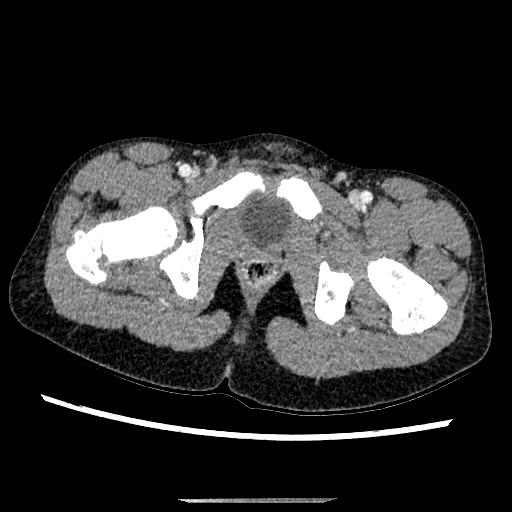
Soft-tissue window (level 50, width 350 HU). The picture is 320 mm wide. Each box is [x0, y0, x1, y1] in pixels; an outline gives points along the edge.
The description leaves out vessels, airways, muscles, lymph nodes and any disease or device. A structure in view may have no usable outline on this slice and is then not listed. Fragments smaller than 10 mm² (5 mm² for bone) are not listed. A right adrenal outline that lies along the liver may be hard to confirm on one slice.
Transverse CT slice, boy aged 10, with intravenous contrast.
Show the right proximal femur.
Outline 151,207 166,209 175,222 177,235 169,247 152,255 122,259 113,263 102,253 96,259 97,267 106,274 105,280 100,284 85,280 73,270 67,259 67,249 75,240 74,232 88,230 101,223 122,220.
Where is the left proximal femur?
Outline 384,257 400,263 419,276 445,301 446,311 432,326 408,335 401,335 393,330 391,309 374,289 367,275 367,265 373,260.
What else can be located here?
- Urinary bladder: outline 255,191 283,198 291,206 293,218 291,233 284,247 277,251 261,253 251,249 245,244 238,231 237,217 240,206
- Rectum: [240, 255, 279, 293]
- Other bones: outline 192,217 201,219 204,243 198,265 197,293 192,298 185,298 178,294 168,275 160,267 160,262 174,252 181,245 182,241 188,243 194,238 194,228 190,221; outline 242,172 250,172 254,175 258,175 262,179 264,189 252,189 237,205 233,207 224,208 217,204 212,204 200,214 195,212 192,203 193,201; outline 293,177 303,180 307,183 320,205 320,211 311,219 306,219 300,216 285,197 277,195 278,188 282,180 287,180; [314, 261, 353, 324]
- Skin surface: outline 253,134 295,138 340,162 360,168 416,174 443,186 463,203 481,241 491,318 489,345 474,365 425,391 382,405 347,411 289,411 260,405 237,395 229,389 226,378 206,391 184,391 145,383 79,357 20,323 10,306 12,274 54,188 81,156 103,144 127,138 157,137 204,144